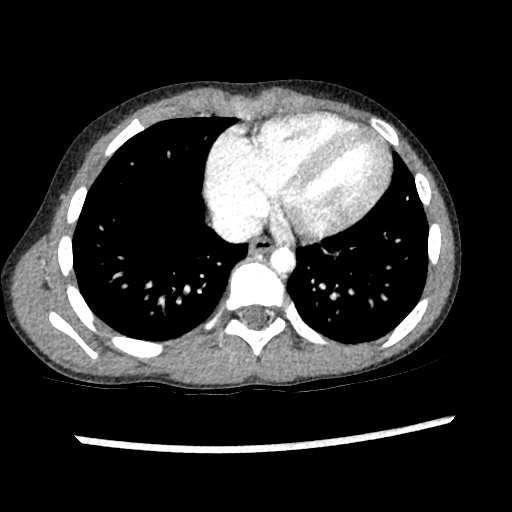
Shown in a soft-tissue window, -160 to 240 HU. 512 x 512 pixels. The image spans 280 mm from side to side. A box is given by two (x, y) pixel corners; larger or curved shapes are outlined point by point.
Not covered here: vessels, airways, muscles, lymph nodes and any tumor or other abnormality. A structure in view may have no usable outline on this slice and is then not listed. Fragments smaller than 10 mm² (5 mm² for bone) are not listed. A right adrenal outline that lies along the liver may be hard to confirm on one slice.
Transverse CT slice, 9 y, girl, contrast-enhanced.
Anatomy:
[{"structure": "right lung", "location": ["outline (179, 118) (234, 119) (217, 135) (207, 151) (198, 194) (203, 206) (203, 224) (228, 244) (243, 244) (247, 248) (245, 255) (229, 269) (221, 296) (204, 319) (173, 337) (157, 339) (139, 333) (131, 335) (107, 323) (84, 298) (74, 268) (74, 233) (92, 185) (116, 152) (151, 126) with a hole (120, 269) (125, 273) (109, 284) (107, 281) with a hole (149, 279) (154, 280) (154, 285) (145, 291) (143, 285) with a hole (206, 280) (207, 285) (200, 294) (196, 294) (194, 289) with a hole (187, 281) (192, 284) (192, 291) (178, 307) (173, 302) (178, 293) (171, 294) (171, 286) (180, 290) with a hole (162, 293) (168, 295) (165, 318) (154, 306)"]},
{"structure": "heart", "location": ["outline (304, 111) (339, 114) (368, 126) (382, 136) (392, 160) (391, 175) (384, 192) (365, 213) (345, 228) (307, 243) (284, 243) (267, 229) (244, 241) (222, 238) (210, 223) (203, 188) (204, 171) (214, 142) (237, 122)"]},
{"structure": "vertebral canal", "location": ["(239, 304)-(272, 330)"]},
{"structure": "esophagus", "location": ["(248, 236)-(275, 255)"]},
{"structure": "left lung", "location": ["outline (395, 156) (399, 157) (413, 179) (427, 223) (427, 269) (423, 288) (410, 311) (382, 335) (372, 339) (341, 341) (315, 329) (303, 319) (288, 292) (288, 281) (298, 265) (299, 248) (316, 245) (325, 256) (335, 261) (343, 250) (359, 247) (350, 245) (350, 238) (344, 247) (329, 251) (323, 242) (357, 224) (377, 204) (392, 183) with a hole (312, 277) (317, 283) (326, 283) (323, 292) (311, 290) (309, 280) with a hole (337, 281) (342, 297) (334, 304) (327, 293) with a hole (381, 291) (390, 299) (389, 302) (379, 298) with a hole (370, 296) (374, 299) (371, 312) (365, 300)"]},
{"structure": "bone", "location": ["outline (51, 312) (56, 313) (69, 324) (85, 344) (97, 354) (97, 356) (95, 358) (91, 357) (72, 337) (53, 326) (49, 320) (49, 315)", "(57, 236)-(71, 275)", "outline (82, 187) (85, 189) (86, 192) (81, 209) (77, 217) (72, 222) (69, 222) (67, 219) (67, 211) (69, 204) (76, 191)", "outline (70, 286) (74, 287) (78, 291) (91, 312) (93, 318) (92, 323) (95, 329) (94, 330) (90, 329) (85, 325) (73, 310) (67, 294) (67, 289)", "outline (135, 119) (143, 128) (129, 137) (110, 154) (107, 155) (106, 150) (110, 143) (120, 132)", "(112, 337)-(161, 358)", "outline (278, 318) (282, 319) (284, 322) (283, 329) (272, 336) (262, 346) (257, 355) (253, 352) (251, 346) (242, 337) (236, 334) (229, 334) (225, 331) (226, 327) (232, 320) (237, 320) (248, 329) (260, 331) (267, 328)", "(226, 262)-(283, 309)", "outline (292, 303) (300, 320) (314, 331) (324, 341) (324, 343) (316, 343) (311, 341) (301, 335) (296, 330) (288, 318) (286, 311) (288, 306)", "outline (373, 119) (384, 122) (392, 128) (398, 140) (396, 145) (388, 141) (372, 125)", "outline (424, 299) (427, 301) (426, 308) (415, 326) (401, 339) (389, 346) (385, 346) (384, 344) (390, 338) (394, 330)", "(416, 174)-(431, 204)", "(428, 224)-(441, 263)"]},
{"structure": "body surface (skin)", "location": ["outline (286, 79) (328, 82) (370, 98) (402, 122) (432, 159) (453, 203) (461, 251) (455, 296) (437, 330) (411, 353) (378, 369) (297, 385) (252, 385) (229, 389) (187, 389) (156, 383) (97, 385) (71, 379) (47, 366) (21, 340) (10, 322) (1, 298) (1, 264) (34, 217) (60, 161) (75, 138) (108, 110) (164, 86) (195, 81)"]}]